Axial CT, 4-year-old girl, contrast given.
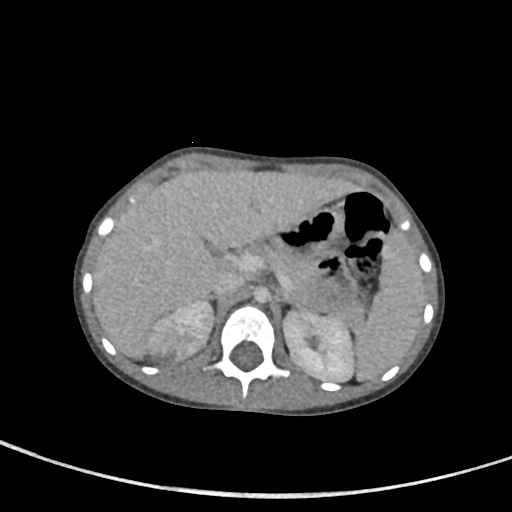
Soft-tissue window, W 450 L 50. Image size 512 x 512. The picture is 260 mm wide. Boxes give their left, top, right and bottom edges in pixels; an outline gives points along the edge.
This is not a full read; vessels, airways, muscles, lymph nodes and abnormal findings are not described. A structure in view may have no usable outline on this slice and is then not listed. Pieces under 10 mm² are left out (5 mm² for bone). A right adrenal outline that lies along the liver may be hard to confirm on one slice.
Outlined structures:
[{"structure": "spinal canal", "location": ["left=232, top=342, right=261, bottom=370"]},
{"structure": "liver", "location": ["outline (199, 172) (301, 174) (350, 182) (356, 189) (324, 203) (279, 231) (220, 254) (215, 262) (211, 293) (187, 301) (157, 319) (143, 336) (142, 353) (138, 357) (130, 357) (109, 339) (95, 312) (93, 282) (99, 254) (120, 220) (154, 190) (174, 178)"]},
{"structure": "spleen", "location": ["outline (394, 232) (400, 232) (405, 237) (419, 267) (425, 292) (421, 318) (414, 340) (399, 360) (375, 377) (360, 381) (357, 378) (356, 335) (368, 318) (370, 306) (380, 288) (383, 249)"]},
{"structure": "stomach", "location": ["outline (325, 207) (333, 208) (337, 212) (341, 223) (341, 233) (336, 242) (328, 249) (307, 259) (291, 259) (277, 254) (270, 247) (267, 242) (270, 237) (309, 214)"]},
{"structure": "pancreas", "location": ["outline (254, 244) (259, 244) (269, 255) (273, 257) (293, 263) (303, 264) (312, 269) (316, 279) (316, 295) (312, 304) (304, 306) (296, 303) (292, 299) (290, 278) (275, 262) (250, 253) (248, 248)", "left=338, top=308, right=363, bottom=332"]},
{"structure": "small intestine", "location": ["outline (332, 250) (339, 251) (345, 266) (356, 284) (371, 293) (371, 300) (366, 313) (352, 306) (343, 307) (328, 314) (312, 309) (318, 294) (318, 283) (314, 269) (307, 262)"]},
{"structure": "large intestine", "location": ["outline (360, 189) (374, 194) (383, 202) (391, 225) (381, 249) (377, 280) (372, 288) (363, 287) (357, 282) (338, 248) (344, 232) (340, 211) (345, 198)"]},
{"structure": "right kidney", "location": ["outline (197, 300) (205, 300) (212, 309) (212, 325) (204, 344) (195, 353) (179, 361) (168, 362) (146, 357) (144, 344) (148, 331) (167, 315)"]},
{"structure": "left kidney", "location": ["outline (300, 308) (318, 315) (335, 316) (346, 326) (352, 343) (354, 363) (353, 374) (346, 381) (330, 382) (317, 379) (302, 370) (290, 356) (284, 338) (283, 321) (290, 310)"]},
{"structure": "bones", "location": ["left=83, top=273, right=92, bottom=291", "left=98, top=218, right=113, bottom=234", "left=102, top=339, right=115, bottom=354", "left=142, top=367, right=157, bottom=374", "outline (247, 306) (256, 308) (267, 318) (273, 330) (274, 339) (271, 362) (277, 369) (289, 373) (286, 376) (270, 374) (265, 379) (255, 377) (249, 381) (244, 395) (241, 381) (234, 376) (225, 375) (216, 365) (224, 356) (221, 338) (226, 322) (235, 311) with a hole (244, 338) (253, 340) (262, 350) (264, 357) (264, 361) (250, 372) (243, 372) (228, 359) (231, 349)", "left=321, top=383, right=339, bottom=390", "left=382, top=366, right=398, bottom=380", "left=401, top=221, right=408, bottom=229", "left=419, top=254, right=431, bottom=271", "left=424, top=304, right=432, bottom=322"]},
{"structure": "skin surface", "location": ["outline (188, 147) (214, 147) (273, 156) (348, 158) (376, 169) (396, 187) (435, 246) (444, 286) (443, 316) (435, 340) (416, 370) (401, 385) (374, 401) (351, 409) (294, 416) (169, 403) (139, 391) (106, 368) (90, 347) (76, 312) (73, 283) (78, 253) (91, 221) (114, 193) (157, 159)"]}]